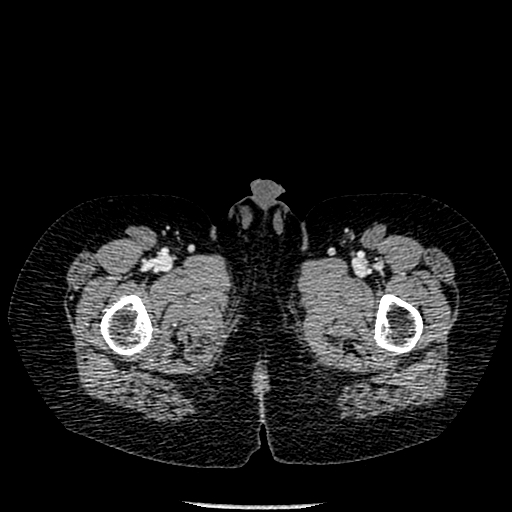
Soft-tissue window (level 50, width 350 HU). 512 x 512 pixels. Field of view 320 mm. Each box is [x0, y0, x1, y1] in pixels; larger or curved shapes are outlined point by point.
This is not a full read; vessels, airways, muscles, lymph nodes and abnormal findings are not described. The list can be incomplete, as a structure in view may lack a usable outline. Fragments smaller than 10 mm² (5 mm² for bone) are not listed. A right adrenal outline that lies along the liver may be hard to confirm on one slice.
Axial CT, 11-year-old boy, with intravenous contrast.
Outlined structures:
- Gonads (testes): [239, 204, 251, 229]; [273, 209, 282, 234]
- Right proximal femur: [101, 295, 151, 354]
- Left proximal femur: [375, 294, 422, 351]
- Outer skin contour: outline 260,180 275,183 288,206 298,213 336,196 382,192 420,194 450,206 481,233 510,277 510,297 489,359 459,410 439,433 423,443 364,461 319,466 283,463 267,451 260,450 244,464 232,469 182,467 119,451 68,428 34,383 14,339 9,318 10,299 18,274 41,235 56,219 78,204 122,194 177,196 193,202 210,216 219,217